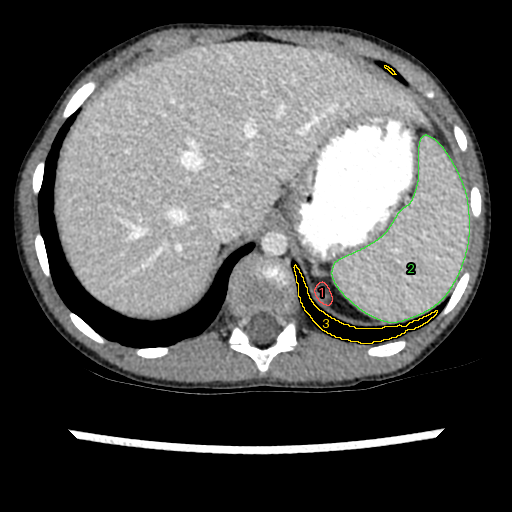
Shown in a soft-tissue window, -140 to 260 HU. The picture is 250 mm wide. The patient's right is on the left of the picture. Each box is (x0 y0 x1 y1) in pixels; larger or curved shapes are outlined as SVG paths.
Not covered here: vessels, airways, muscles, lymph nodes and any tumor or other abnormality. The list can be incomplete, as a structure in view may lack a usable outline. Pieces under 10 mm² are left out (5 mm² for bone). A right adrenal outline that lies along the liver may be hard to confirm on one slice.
Pediatric CT, axial slice, boy aged 8, contrast-enhanced.
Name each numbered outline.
1: left kidney
2: spleen
3: left lung
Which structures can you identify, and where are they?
Vertebral canal: (249 313 277 343)
Right lung: outline M69 120L71 122L55 160L51 213L65 263L77 283L96 302L130 320H171L195 308L214 285L223 264L237 250L251 246L233 264L227 276L223 300L202 331L168 345H125L99 333L60 296L52 278L40 228L38 197L48 155L61 128Z
Left lung: outline M295 264L303 277L307 292L313 303L320 310L344 324L356 328H381L399 324L405 326L409 322L417 320L435 310H437V312L422 325L414 329H408L396 337L381 341L360 343L335 337L322 330L304 310L298 296V284L293 267Z; (384 65 396 74)
Liver: outline M226 42L313 49L339 56L401 90L431 122L433 130L397 112H363L338 121L319 139L300 169L278 192L263 221L251 231L241 229L232 203L215 201L208 205L206 219L209 229L218 239V247L209 278L192 304L157 318L124 313L104 303L85 287L64 247L56 211V182L65 142L89 104L122 77L179 52Z
Spleen: outline M425 134L443 147L465 189L469 214L467 249L455 281L437 304L408 319L387 322L365 313L346 298L334 283L331 271L335 261L380 237L397 213L410 202L418 180L419 141Z
Stomach: outline M363 114L400 115L413 124L416 132L415 183L377 237L353 251L319 261L299 244L280 201L298 181L322 138L340 122Z
Left adrenal: (311 264 328 276)
Left kidney: (314 281 332 305)
Bone: (32 163 43 192); (35 235 48 275); outline M90 82L94 85L93 90L90 94L72 113L67 116H64V111L72 96L83 85Z; outline M70 314H74L81 319L103 341L98 342L79 330L71 320Z; (137 348 167 358); outline M289 324H292L294 327L296 341L295 345L290 350L281 351L276 354L269 362L267 369L264 371H261L255 361L247 354L237 351L231 347L232 345L230 343V338L236 328H238L247 337L248 343L252 347L259 350H266L276 344L278 336Z; (263 264 286 283); (368 341 405 356); (444 273 469 313); (454 126 467 150); (470 187 481 216)
Body surface (skin): outline M179 23L321 25L364 32L396 46L422 63L457 103L475 135L487 177L490 203L487 256L481 279L466 311L448 335L415 367L390 379L318 392L277 387L164 389L139 383L98 365L75 348L50 321L28 283L16 245L14 193L23 161L65 89L89 63L142 32Z